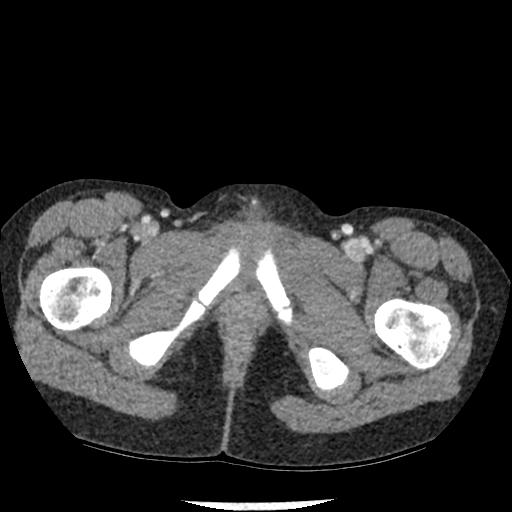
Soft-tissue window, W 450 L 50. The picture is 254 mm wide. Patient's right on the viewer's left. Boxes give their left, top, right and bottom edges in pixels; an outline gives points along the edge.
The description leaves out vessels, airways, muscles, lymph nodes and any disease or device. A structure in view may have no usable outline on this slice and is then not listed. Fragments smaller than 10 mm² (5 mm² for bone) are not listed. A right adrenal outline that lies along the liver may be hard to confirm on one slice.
Axial CT, girl, 8 years old, contrast-enhanced.
Outlined structures:
Right proximal femur: outline (70, 268) (100, 270) (110, 282) (111, 302) (103, 313) (89, 323) (78, 329) (65, 330) (55, 327) (45, 316) (40, 303) (40, 288) (47, 276) (58, 270). Left proximal femur: outline (392, 299) (433, 306) (446, 315) (451, 335) (443, 356) (434, 365) (423, 369) (413, 366) (376, 333) (375, 313) (383, 303). The other bones are at outline (232, 249) (238, 253) (238, 272) (204, 306) (201, 315) (178, 333) (153, 365) (146, 366) (134, 359) (129, 353) (130, 342) (146, 334) (158, 331) (171, 331) (176, 328) (192, 302) (195, 300) (201, 303) (198, 298) (199, 292); outline (268, 251) (272, 256) (273, 262) (276, 267) (277, 275) (284, 289) (285, 295) (289, 300) (289, 304) (287, 306) (291, 309) (291, 320) (289, 322) (286, 322) (278, 316) (279, 313) (273, 307) (256, 275) (258, 262); left=309, top=347, right=348, bottom=389. Skin surface: outline (79, 179) (144, 184) (183, 203) (233, 184) (278, 184) (297, 190) (323, 209) (335, 213) (390, 206) (429, 210) (448, 216) (480, 238) (510, 276) (510, 299) (485, 367) (465, 401) (432, 438) (411, 449) (362, 462) (281, 467) (228, 457) (140, 455) (88, 442) (65, 425) (32, 379) (1, 300) (0, 271) (1, 224) (44, 190).